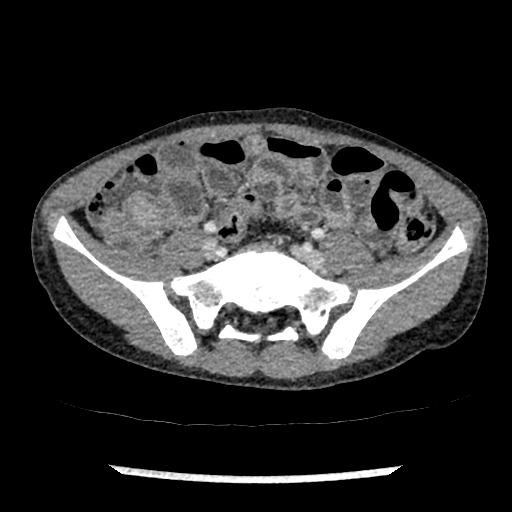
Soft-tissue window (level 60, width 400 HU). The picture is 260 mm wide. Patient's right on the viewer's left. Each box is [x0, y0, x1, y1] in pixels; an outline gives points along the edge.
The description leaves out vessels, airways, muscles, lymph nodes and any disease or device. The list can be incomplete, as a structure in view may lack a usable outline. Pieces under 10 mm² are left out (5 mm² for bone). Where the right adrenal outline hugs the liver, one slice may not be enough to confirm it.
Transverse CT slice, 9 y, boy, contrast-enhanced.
Structures:
[{"structure": "small intestine", "location": ["outline 251,134 284,136 317,144 327,154 341,146 365,146 412,178 423,197 423,207 407,213 400,220 388,248 373,249 356,235 351,226 333,228 323,220 302,224 294,218 279,218 273,205 252,189 247,169 239,166 233,170 236,182 230,193 218,195 206,189 202,191 206,209 199,220 185,226 171,225 172,208 158,147 175,139 231,139"]},
{"structure": "large intestine", "location": ["outline 146,153 153,154 159,162 170,216 161,231 157,249 149,254 137,255 120,251 105,241 88,221 85,207 100,186 118,176 129,161", "[218, 192, 263, 243]", "[395, 211, 435, 255]"]},
{"structure": "bones", "location": ["outline 62,216 86,250 112,271 137,281 160,281 163,283 168,301 184,316 193,334 196,348 191,353 187,355 174,353 165,342 146,307 133,292 107,274 87,256 54,237 56,225", "outline 248,251 283,254 324,280 344,284 350,295 344,303 330,308 325,325 314,334 308,331 300,311 289,304 267,311 251,311 232,301 226,302 217,311 210,327 199,327 189,298 176,293 171,287 172,281 205,271", "[219, 325, 258, 341]", "[268, 327, 298, 340]", "outline 456,226 461,230 467,244 463,251 440,262 384,301 361,329 351,351 345,357 331,359 323,352 322,346 333,325 351,309 358,290 385,288 407,279 435,257"]},
{"structure": "skin surface", "location": ["outline 271,107 306,110 386,138 443,168 473,192 487,224 487,270 481,302 463,334 444,347 422,353 366,379 319,389 285,391 222,385 155,371 111,355 74,331 47,296 32,259 32,222 46,190 78,164 164,124 206,112"]}]